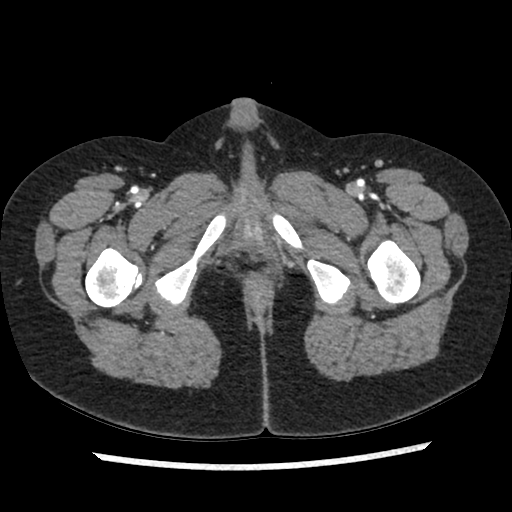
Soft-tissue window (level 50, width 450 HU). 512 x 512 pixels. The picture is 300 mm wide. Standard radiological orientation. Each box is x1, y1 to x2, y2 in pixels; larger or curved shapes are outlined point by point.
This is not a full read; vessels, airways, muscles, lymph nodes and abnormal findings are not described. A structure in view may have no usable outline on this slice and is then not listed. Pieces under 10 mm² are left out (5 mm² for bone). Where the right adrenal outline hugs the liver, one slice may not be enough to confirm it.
Axial CT, boy aged 10, with intravenous contrast.
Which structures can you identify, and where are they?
[{"structure": "right proximal femur", "location": ["outline [106, 248, 117, 251, 134, 265, 141, 275, 141, 283, 119, 303, 112, 306, 102, 306, 95, 303, 88, 295, 85, 286, 87, 272]"], "area": "7.9 cm²"},
{"structure": "left proximal femur", "location": ["outline [387, 240, 399, 247, 414, 265, 421, 279, 417, 292, 409, 299, 401, 302, 391, 303, 383, 298, 366, 265, 367, 260, 374, 251]"], "area": "8.0 cm²"},
{"structure": "other bones", "location": ["outline [219, 215, 222, 215, 225, 219, 225, 225, 221, 233, 197, 259, 196, 270, 184, 298, 179, 303, 173, 304, 162, 297, 159, 293, 155, 285, 156, 281, 182, 266, 192, 258, 206, 229, 212, 220]", "outline [275, 215, 281, 216, 290, 224, 301, 242, 301, 247, 295, 247, 291, 245, 279, 234, 273, 224, 273, 218]", "outline [311, 259, 336, 268, 349, 280, 350, 282, 347, 289, 342, 296, 334, 303, 324, 301, 320, 296, 316, 284, 307, 267, 307, 263]"]},
{"structure": "skin surface", "location": ["outline [239, 98, 265, 104, 331, 136, 380, 132, 413, 138, 459, 159, 487, 184, 510, 219, 510, 297, 493, 349, 473, 385, 418, 415, 352, 435, 320, 439, 260, 435, 232, 441, 186, 441, 144, 435, 108, 425, 59, 402, 35, 381, 22, 358, 1, 298, 1, 214, 16, 188, 42, 163, 73, 146, 109, 136, 156, 140, 191, 118]"]}]